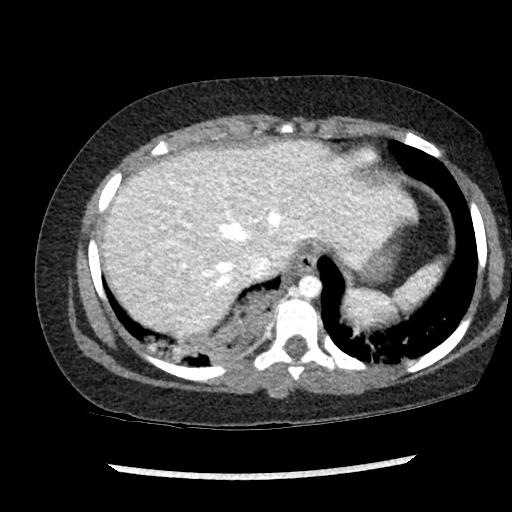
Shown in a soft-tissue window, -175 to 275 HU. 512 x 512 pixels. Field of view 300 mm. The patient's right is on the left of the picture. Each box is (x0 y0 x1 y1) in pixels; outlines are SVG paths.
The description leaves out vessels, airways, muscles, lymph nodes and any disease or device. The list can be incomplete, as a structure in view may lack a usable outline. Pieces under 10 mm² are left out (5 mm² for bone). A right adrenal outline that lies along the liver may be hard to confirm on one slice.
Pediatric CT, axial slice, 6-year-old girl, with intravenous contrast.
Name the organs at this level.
Spinal canal, right lung, left lung, heart, esophagus, liver, spleen and stomach.
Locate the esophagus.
At (296 253 316 273); 1.2 cm².
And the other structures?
Spinal canal: (282 334 310 359)
Right lung: (115 305 122 316)
Left lung: outline M323 258L328 260L335 267L343 281V288L337 298L338 301L335 308V313H331L329 315V328L331 330L340 326L349 333L347 337L353 342L356 339H361L364 347L363 352L360 355L357 353L352 355L341 349L334 342L328 328L325 325L322 317V293L324 291V282L318 268V262Z; (383 346 396 356); outline M392 141L420 150L445 167L465 201L475 241V279L467 308L457 320L455 328L425 352L418 347L405 351L403 348L410 345V337L405 334L395 343L394 337L398 335L392 331L409 322L438 295L458 257V234L446 200L437 189L401 165L390 149Z; 27.0 cm²
Heart: (342 142 400 182); 5.6 cm²
Liver: outline M289 138H311L325 143L350 162L353 166L351 172L359 180L396 185L413 201L418 212L417 220L401 222L358 269L351 267L334 249L313 240L306 241L286 268L266 279L244 284L214 326L199 337H172L153 331L133 319L112 292L101 253L104 220L123 184L137 172L191 150L245 148Z; 133.0 cm²
Spleen: outline M437 254L449 258L445 270L428 295L408 315L389 325L372 329L355 327L346 320L341 304L349 287L372 288L391 296L396 288Z; 12.5 cm²
Stomach: outline M398 227L400 228L399 253L397 266L393 276L387 283L383 285L372 286L362 283L355 276V272L361 269L375 255Z; 4.8 cm²
Bones: (88 242 102 295); outline M116 174H119L121 177L119 185L108 205L103 210H101L99 208L101 192L108 181Z; outline M151 358H155L164 362L188 368H207L212 366H220L223 369V372L220 375L203 380L187 379L162 369L153 363L150 359Z; (153 142 167 154); outline M292 299L307 302L315 312L318 319L317 345L326 355L329 352L324 342L326 338H329L337 348L358 360L363 367L361 369H346L338 366L329 368L313 360L304 361L302 358L309 348L305 338L299 334L290 336L283 344L282 348L290 358L289 361H276L262 369L256 367L255 360L268 351L276 339L278 306L282 302Z; (283 126 291 131); (289 367 302 378); outline M408 134H413L428 142L437 150L438 153L436 155H433L418 147L408 144L406 142V137Z; outline M463 322L467 323L463 335L459 341L445 355L433 363L418 370H410V367L412 365L444 342Z; outline M474 205L479 211L485 232L486 255L485 262L483 264L480 263L478 257L476 236L472 221V206Z
Skin surface: outline M313 74L375 78L417 90L464 118L485 144L510 213L511 271L510 298L493 349L478 380L463 393L427 405L313 425H260L241 429L165 425L106 411L89 402L65 377L51 354L40 325L34 289V264L42 221L52 195L73 159L112 116L154 92L204 80Z